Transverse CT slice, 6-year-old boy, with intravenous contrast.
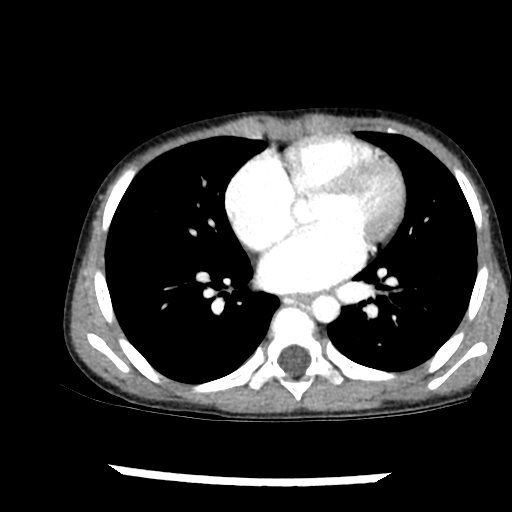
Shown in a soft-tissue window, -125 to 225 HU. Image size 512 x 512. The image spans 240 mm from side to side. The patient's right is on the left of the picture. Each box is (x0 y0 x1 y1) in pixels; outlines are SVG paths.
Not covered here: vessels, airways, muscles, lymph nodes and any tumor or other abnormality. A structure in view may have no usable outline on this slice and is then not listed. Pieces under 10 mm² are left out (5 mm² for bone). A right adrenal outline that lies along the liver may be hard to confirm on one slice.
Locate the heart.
Outline M328 133L347 134L387 154L401 175L405 194L403 212L391 231L370 245L367 262L351 277L314 292L281 294L268 291L258 283V255L242 244L226 211L228 185L239 170L265 149L279 152L306 136Z.
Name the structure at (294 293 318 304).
Esophagus.
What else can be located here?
- Vertebral canal: outline M293 345L304 348L311 358V362L305 371L298 376L290 375L282 369L277 363V358L279 354L284 349Z
- Right lung: outline M214 138H244L264 144L234 171L223 192L225 217L249 261L251 276L243 285L234 286L227 275L218 282L205 269H198L191 279L168 284L161 290L167 292L195 282L200 284L203 288L201 298L209 301L210 312L218 318L223 317L227 299L244 289L248 294L274 296L278 303L261 340L232 371L214 379L191 383L173 379L159 371L124 332L108 288L106 245L118 205L143 170L169 152Z with a hole M208 215L214 219L217 233L205 221Z
- Left lung: outline M368 132L408 138L440 162L457 183L471 213L475 231V278L467 306L451 334L426 359L406 369H382L359 363L343 353L328 334V327L348 306L358 308L369 322L380 314L376 302L379 296H384L405 313L390 295L418 290L414 285H401L397 276L388 273L385 265H380L369 281L357 278L396 235L408 204V188L400 164L383 147L362 136Z
- Bone: outline M90 333L95 334L105 342L106 345L127 366L128 370L126 372L122 371L104 353L95 348L89 342L87 335Z; outline M98 272L102 275L109 294L112 313L110 321H108L101 312L95 294L94 280L95 275Z; outline M128 171L133 172L131 179L123 192L108 225L104 229L103 214L108 198L114 186Z; outline M122 339L130 344L144 358L156 374L158 381H153L145 376L129 360L120 345V340Z; outline M258 348H260L262 351L263 361L253 370L249 378L244 383L215 391L203 392L196 390L198 386L227 376L240 368L255 354Z; outline M285 308H296L307 315L313 324L311 336L320 345L321 356L329 364L330 367L328 369L331 372L328 375L320 373L308 375L306 370L311 363L310 351L302 345L290 343L279 351L276 359L284 375L279 377L272 375L256 389L250 383L268 360L267 350L275 338L273 325L279 312Z; (281 380 311 399); outline M329 342L340 354L349 360L367 368L385 372L390 374L392 377L381 380H363L354 379L347 376L340 367L328 357L326 347Z; (334 376 342 383); outline M479 342H483L486 345L487 349L485 353L479 356L470 357L464 361L437 387L431 389L428 386L432 380L441 377L451 369L475 344Z; outline M460 333L463 335L456 350L441 366L433 371H430L429 369L432 360L439 349L446 342Z; outline M457 170L462 173L470 183L478 200L481 212V223L479 226L474 219L470 206L456 177Z; outline M484 267L487 271L486 288L482 298V302L477 312L472 318H470L469 306L472 292L478 274Z
- Body surface (skin): outline M318 106L378 108L421 120L451 139L481 178L510 255V303L491 354L471 391L452 405L405 415L266 422L234 421L199 413L152 409L122 400L98 387L72 358L64 336L63 317L82 226L108 174L144 142L184 124L242 111Z